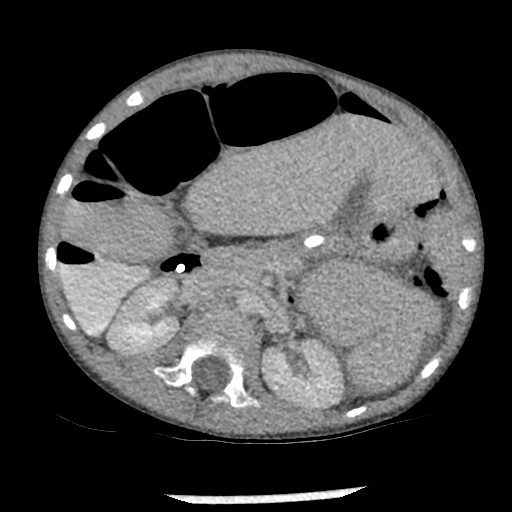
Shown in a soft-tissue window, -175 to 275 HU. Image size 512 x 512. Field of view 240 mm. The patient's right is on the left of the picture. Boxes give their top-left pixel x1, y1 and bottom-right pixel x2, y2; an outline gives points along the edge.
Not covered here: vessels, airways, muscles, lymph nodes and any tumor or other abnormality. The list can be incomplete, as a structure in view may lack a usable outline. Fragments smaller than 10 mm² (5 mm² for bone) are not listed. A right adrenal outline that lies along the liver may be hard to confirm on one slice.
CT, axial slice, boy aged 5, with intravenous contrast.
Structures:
Large intestine: outline [278, 69, 304, 70, 327, 78, 337, 94, 336, 110, 318, 125, 290, 137, 265, 145, 223, 151, 207, 169, 163, 201, 161, 206, 176, 227, 174, 245, 150, 263, 152, 273, 125, 296, 103, 331, 96, 336, 86, 334, 78, 325, 64, 294, 56, 265, 56, 245, 66, 200, 87, 152, 117, 122, 162, 94]; outline [335, 258, 347, 258, 377, 268, 432, 300, 413, 368, 398, 385, 382, 393, 364, 395, 352, 389, 346, 374, 346, 356, 351, 348, 334, 345, 299, 306, 298, 289, 304, 277]
Right kidney: outline [159, 277, 173, 278, 178, 285, 177, 291, 143, 320, 148, 324, 153, 324, 166, 316, 174, 316, 178, 322, 176, 332, 164, 344, 145, 352, 127, 354, 112, 349, 106, 341, 106, 333, 114, 317, 137, 289]
Duodenum: outline [233, 245, 248, 246, 251, 249, 241, 255, 215, 263, 183, 277, 163, 274, 157, 268, 158, 263, 162, 259, 177, 252, 199, 251]
Liver: outline [346, 114, 387, 124, 407, 136, 431, 164, 438, 179, 437, 192, 407, 208, 369, 217, 375, 178, 368, 171, 360, 171, 352, 177, 329, 217, 306, 229, 271, 235, 216, 234, 198, 227, 188, 217, 184, 197, 217, 163, 298, 136]; x1=420 y1=210 x2=462 y2=298
Spinal canal: x1=193 y1=356 x2=228 y2=387
Pancreas: outline [258, 249, 266, 250, 277, 256, 296, 257, 301, 261, 302, 267, 298, 272, 291, 275, 282, 265, 277, 262, 272, 262, 266, 266, 258, 278, 247, 282, 226, 279, 218, 275, 212, 269, 212, 267, 217, 264, 239, 258]
Left kidney: outline [303, 338, 312, 338, 322, 343, 337, 359, 342, 376, 343, 392, 339, 401, 332, 406, 311, 408, 297, 405, 275, 393, 264, 380, 261, 361, 264, 351, 269, 346, 274, 346, 281, 351, 295, 376, 310, 375, 300, 345]
Stomach: outline [392, 213, 407, 216, 416, 228, 413, 249, 402, 260, 374, 260, 353, 249, 318, 254, 284, 255, 274, 253, 269, 247, 276, 240, 321, 228, 352, 230, 375, 218]
Gallbladder: outline [363, 173, 369, 174, 373, 178, 373, 188, 367, 213, 364, 219, 361, 223, 352, 228, 331, 225, 329, 221, 330, 218, 342, 200, 350, 184, 356, 176]
Small intestine: outline [419, 240, 423, 244, 428, 259, 443, 277, 445, 288, 450, 298, 450, 300, 446, 303, 439, 303, 429, 294, 418, 289, 390, 271, 390, 266, 392, 264, 406, 260, 412, 255]; outline [441, 188, 445, 191, 448, 204, 444, 207, 432, 211, 418, 224, 409, 214, 410, 208, 417, 202, 435, 198]
Spleen: x1=427 y1=306 x2=442 y2=335
Skeleton: x1=46 y1=249 x2=55 y2=268; x1=58 y1=175 x2=71 y2=192; x1=64 y1=316 x2=74 y2=328; x1=87 y1=124 x2=104 y2=138; x1=127 y1=92 x2=141 y2=105; outline [198, 344, 211, 344, 212, 347, 208, 353, 196, 358, 193, 361, 191, 365, 191, 378, 186, 383, 180, 385, 168, 383, 156, 372, 158, 368, 175, 367, 180, 362, 186, 349, 190, 346]; outline [231, 358, 241, 367, 242, 387, 245, 393, 254, 400, 255, 403, 253, 405, 236, 407, 230, 402, 230, 399, 225, 391, 225, 388, 231, 381, 233, 376, 230, 364]; x1=349 y1=408 x2=363 y2=416; x1=422 y1=360 x2=437 y2=376; x1=459 y1=290 x2=468 y2=307; x1=464 y1=240 x2=474 y2=250
Outer skin contour: outline [220, 49, 274, 52, 392, 92, 426, 114, 445, 134, 461, 160, 477, 201, 483, 230, 484, 268, 477, 310, 461, 349, 441, 379, 420, 401, 395, 417, 354, 431, 304, 440, 230, 439, 187, 430, 144, 413, 100, 387, 72, 359, 52, 327, 38, 278, 38, 230, 46, 195, 67, 151, 90, 120, 134, 82, 175, 60]